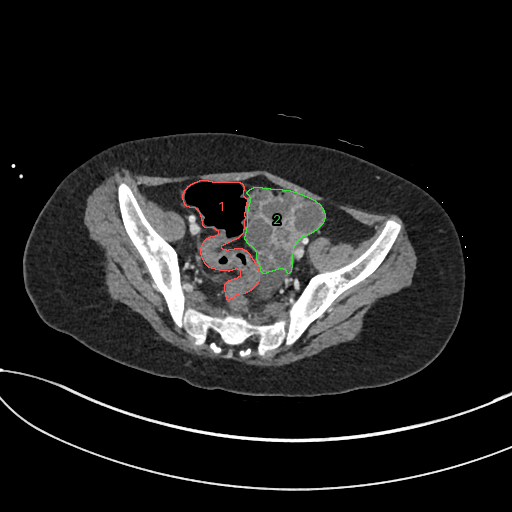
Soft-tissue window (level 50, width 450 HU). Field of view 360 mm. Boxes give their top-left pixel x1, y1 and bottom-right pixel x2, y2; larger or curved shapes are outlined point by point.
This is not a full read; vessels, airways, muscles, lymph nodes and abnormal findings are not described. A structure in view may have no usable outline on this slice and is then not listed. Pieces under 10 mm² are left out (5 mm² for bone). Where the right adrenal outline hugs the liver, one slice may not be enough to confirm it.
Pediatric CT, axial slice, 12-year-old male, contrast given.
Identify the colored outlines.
1: large intestine
2: small intestine
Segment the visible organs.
Small intestine: outline [253, 187, 297, 192, 315, 200, 324, 210, 323, 223, 295, 244, 289, 273, 282, 268, 262, 273, 255, 250, 244, 239, 250, 201, 246, 192]
Large intestine: outline [199, 180, 240, 182, 244, 186, 243, 195, 247, 198, 243, 233, 221, 247, 227, 250, 246, 250, 257, 265, 259, 281, 251, 290, 228, 300, 224, 284, 239, 276, 240, 271, 236, 268, 229, 271, 219, 270, 204, 263, 200, 247, 206, 238, 216, 235, 218, 231, 212, 227, 204, 227, 199, 212, 194, 207, 186, 206, 182, 199, 187, 186]
Rectum: outline [238, 296, 244, 296, 248, 300, 248, 308, 244, 313, 234, 313, 230, 311, 227, 307, 228, 303]
Bones: outline [122, 184, 130, 189, 147, 222, 177, 256, 184, 298, 181, 318, 184, 318, 188, 310, 193, 310, 220, 320, 227, 317, 240, 318, 255, 327, 272, 326, 281, 321, 284, 323, 284, 334, 276, 347, 261, 354, 260, 333, 248, 335, 238, 343, 228, 343, 211, 327, 205, 330, 205, 338, 198, 344, 195, 337, 176, 323, 166, 299, 155, 286, 146, 263, 124, 226, 118, 196, 118, 189]; x1=210 y1=343 x2=220 y2=352; x1=240 y1=349 x2=250 y2=355; outline [390, 220, 399, 224, 400, 227, 379, 265, 367, 277, 343, 291, 320, 316, 309, 323, 294, 341, 287, 343, 291, 320, 290, 311, 310, 280, 321, 273, 335, 271, 355, 261, 372, 245]
Skin surface: outline [198, 132, 238, 134, 270, 142, 341, 150, 404, 178, 433, 198, 445, 211, 457, 233, 465, 270, 459, 319, 440, 353, 416, 373, 382, 387, 336, 395, 268, 397, 202, 389, 177, 379, 145, 373, 112, 361, 48, 325, 36, 311, 26, 290, 23, 257, 34, 223, 56, 188, 85, 161, 117, 144]